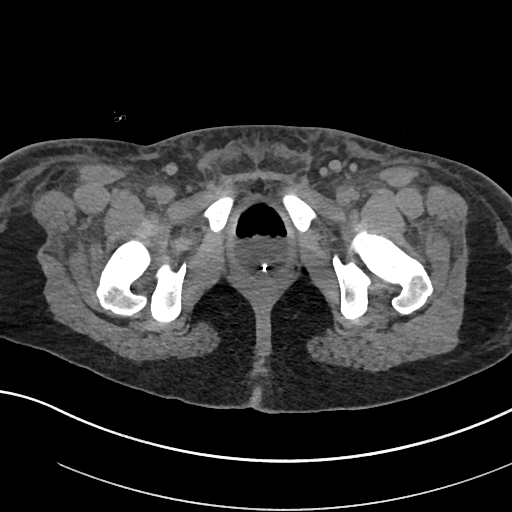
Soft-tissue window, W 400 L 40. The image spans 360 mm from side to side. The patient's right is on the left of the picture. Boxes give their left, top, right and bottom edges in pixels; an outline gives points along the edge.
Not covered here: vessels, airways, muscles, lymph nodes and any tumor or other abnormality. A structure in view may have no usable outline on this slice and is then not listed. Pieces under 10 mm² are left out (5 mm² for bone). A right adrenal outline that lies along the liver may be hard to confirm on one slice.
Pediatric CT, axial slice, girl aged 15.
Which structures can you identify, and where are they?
Urinary bladder: outline (251, 192) (266, 194) (275, 199) (291, 223) (296, 243) (295, 260) (291, 269) (281, 277) (268, 280) (245, 279) (234, 275) (230, 270) (226, 251) (228, 224) (240, 198). Rectum at left=254, top=304, right=269, bottom=315. Uterus and cervix: left=247, top=282, right=278, bottom=303. The right proximal femur is at outline (130, 240) (138, 240) (144, 244) (151, 261) (147, 269) (129, 287) (135, 295) (144, 294) (147, 303) (136, 314) (125, 316) (103, 309) (98, 302) (95, 291) (100, 282) (102, 270) (110, 256) (120, 245). The left proximal femur is at outline (361, 230) (387, 237) (422, 263) (433, 290) (418, 310) (409, 315) (397, 313) (391, 305) (391, 300) (399, 295) (402, 287) (385, 281) (373, 273) (358, 254) (349, 254) (350, 241). The other bones are at left=151, top=264, right=185, bottom=322; left=205, top=197, right=232, bottom=231; outline (287, 195) (294, 195) (307, 204) (313, 211) (315, 215) (310, 220) (309, 225) (305, 231) (301, 231) (295, 226) (284, 203) (284, 198); left=333, top=257, right=370, bottom=319. Outer skin contour: outline (242, 124) (315, 126) (349, 132) (460, 162) (509, 192) (510, 356) (450, 385) (388, 405) (350, 411) (267, 413) (257, 409) (214, 409) (159, 397) (107, 379) (40, 349) (0, 338) (2, 156) (37, 142) (60, 138) (105, 138) (151, 144) (193, 130).